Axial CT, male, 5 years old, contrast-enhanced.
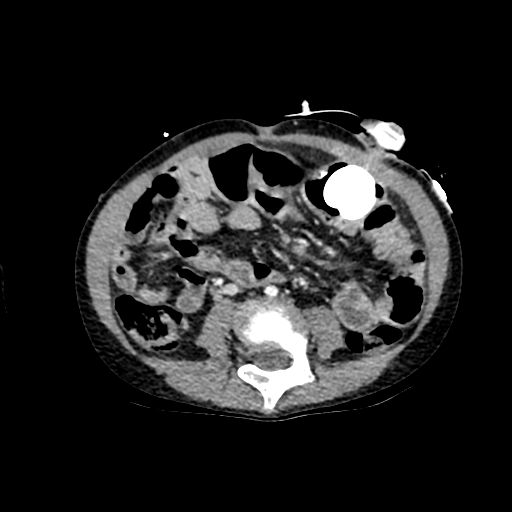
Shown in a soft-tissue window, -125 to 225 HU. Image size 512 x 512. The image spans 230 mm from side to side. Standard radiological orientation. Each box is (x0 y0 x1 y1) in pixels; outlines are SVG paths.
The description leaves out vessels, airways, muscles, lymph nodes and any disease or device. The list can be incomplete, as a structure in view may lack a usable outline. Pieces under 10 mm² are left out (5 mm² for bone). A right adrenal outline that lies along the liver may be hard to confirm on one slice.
Outlined structures:
The small intestine is at outline M246 141L283 152L304 168L344 159L360 166L383 184L411 240L426 250L422 280L424 303L421 314L413 322L401 326L376 321L351 328L339 320L330 300L346 281L355 280L373 302L381 296L394 266L376 258L371 245L359 233L348 235L323 222L299 191H293L291 197L304 220L290 216L274 219L257 208L260 223L255 229L232 228L220 223L215 233H193L198 245L219 250L231 259L251 264L263 262L280 272L286 282L247 288L221 273L207 271L203 301L196 311L187 313L175 302L186 287L176 274L186 263L168 243L156 247L148 238L138 245L127 246L130 253L125 264L135 272L137 287L158 290L166 286L169 290L167 298L160 302L151 301L121 288L112 279L110 257L116 237L143 187L157 173L176 162Z; 58.1 cm². The large intestine is at outline M117 291L127 292L153 304H166L178 309L182 313V319L177 347L171 351L158 352L148 349L133 339L116 314L113 299Z; (344 324 403 354); 8.5 cm². Bones at outline M279 309L281 315L286 317L290 323L291 329L306 340L305 356L313 379L286 389L270 409L264 406V397L261 392L242 379L237 371L246 364L254 365L264 371L285 370L293 364L292 355L279 343L273 340L255 342L244 333L249 328L251 319L258 312L262 310L278 312Z. Skin surface at outline M301 113L312 114L319 121L333 123L355 135L358 133L370 144L385 148L396 158L420 169L451 213L461 249V287L455 314L443 340L417 370L382 391L280 420L224 415L161 399L133 387L100 357L87 334L78 306L76 249L95 203L128 168L180 132L215 120L270 124Z.